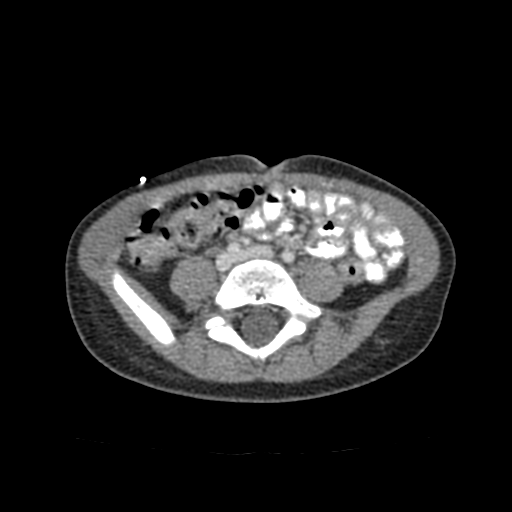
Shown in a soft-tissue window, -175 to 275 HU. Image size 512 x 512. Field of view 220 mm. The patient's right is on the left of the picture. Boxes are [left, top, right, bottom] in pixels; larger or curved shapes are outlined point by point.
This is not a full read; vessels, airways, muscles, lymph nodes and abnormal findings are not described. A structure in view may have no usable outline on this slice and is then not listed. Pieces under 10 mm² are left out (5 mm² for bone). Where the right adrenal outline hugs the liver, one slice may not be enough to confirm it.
CT, axial slice, 4 y, girl, with intravenous and oral contrast.
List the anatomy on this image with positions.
Large intestine: outline 252,184 265,184 267,187 238,229 223,241 152,269 139,269 126,259 123,247 126,232 131,223 153,204 199,189; [338, 260, 364, 284]
Small intestine: outline 272,182 345,194 373,204 402,231 406,243 405,258 387,272 384,281 372,283 367,280 364,267 351,248 341,257 324,259 246,235 242,227
Bones: outline 116,273 120,275 129,287 165,321 174,338 170,343 164,344 156,339 118,294 113,284 113,278; outline 256,259 278,264 292,280 299,294 320,310 315,317 297,314 296,317 305,324 304,331 290,337 263,358 251,356 229,343 213,339 208,335 209,330 205,326 208,320 219,316 224,320 225,326 228,325 253,349 267,345 284,327 292,314 282,305 273,302 247,302 224,309 216,302 216,297 231,271 240,264
Skin surface: outline 230,155 264,161 314,155 334,158 390,182 433,213 451,240 454,271 439,325 415,358 379,379 332,395 277,403 240,403 197,399 142,385 115,373 88,350 72,320 65,287 66,254 79,223 100,203 143,179 197,160